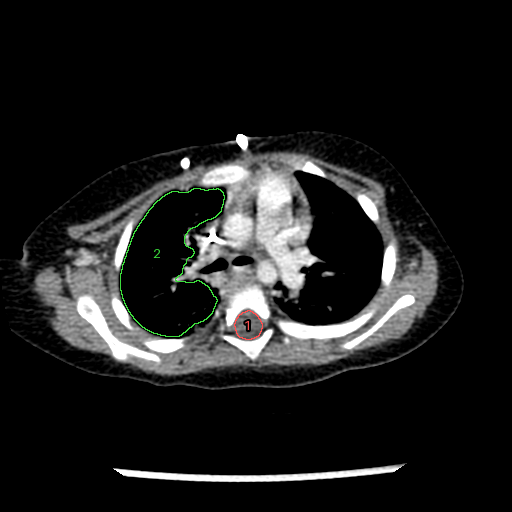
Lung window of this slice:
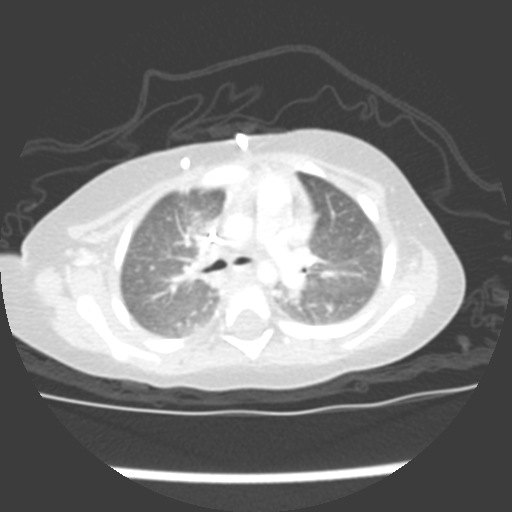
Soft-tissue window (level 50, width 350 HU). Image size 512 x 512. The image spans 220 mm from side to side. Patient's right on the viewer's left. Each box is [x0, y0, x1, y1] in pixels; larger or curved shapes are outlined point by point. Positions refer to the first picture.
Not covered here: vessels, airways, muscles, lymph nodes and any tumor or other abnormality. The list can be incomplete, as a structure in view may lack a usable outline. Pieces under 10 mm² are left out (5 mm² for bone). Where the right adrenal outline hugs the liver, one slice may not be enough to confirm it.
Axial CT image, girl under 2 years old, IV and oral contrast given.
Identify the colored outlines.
1: vertebral canal
2: right lung
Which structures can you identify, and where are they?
Right lung: outline 193,188 218,188 224,199 221,211 215,217 191,228 185,235 184,242 194,253 175,279 201,281 217,301 206,319 195,323 181,335 160,335 142,327 128,311 120,290 122,264 134,231 153,204 171,191 187,192; area 18.4 cm²
Thymus: [225, 183, 241, 210]
Esophagus: [231, 272, 248, 284]
Vertebral canal: outline 247,310 250,310 255,313 262,323 262,328 259,335 251,339 239,337 236,333 234,326 235,320 238,315
Left lung: outline 300,173 322,178 350,196 380,237 381,270 377,285 365,304 344,319 311,322 297,316 291,308 298,305 310,276 324,262 310,245 316,215 298,179; area 15.7 cm²
Bone: outline 85,296 89,297 97,305 104,318 107,328 116,339 139,350 154,354 158,357 159,360 155,361 146,359 130,353 128,353 123,359 116,357 113,354 108,343 96,329 78,312 78,301 81,297; [112, 298, 130, 327]; [115, 223, 131, 266]; [145, 339, 182, 352]; outline 229,165 241,166 247,172 247,176 242,180 233,183 220,183 215,185 209,184 204,180 204,176 207,172 215,168; [224, 330, 271, 357]; outline 254,288 256,288 261,293 264,303 267,307 268,316 266,318 263,318 250,307 245,307 239,311 232,323 228,325 226,319 227,310 232,306 234,297 237,294 248,289; outline 370,312 371,315 357,328 344,335 336,337 296,337 294,335 287,333 280,325 281,322 295,323 304,326 341,325 352,322; [304, 163, 322, 175]; outline 407,294 413,296 414,298 414,301 411,304 398,309 377,329 354,346 350,348 344,347 346,343 365,333 374,326 402,296; [358, 195, 377, 219]; [382, 246, 395, 284]
Body surface (skin): outline 304,132 344,136 380,154 400,174 456,260 461,273 459,299 450,314 424,339 386,359 349,365 304,381 211,386 197,383 159,385 125,376 93,373 47,353 14,332 6,310 1,260 20,257 34,229 85,186 119,166 155,154 217,143 233,144 244,150 253,138 277,138